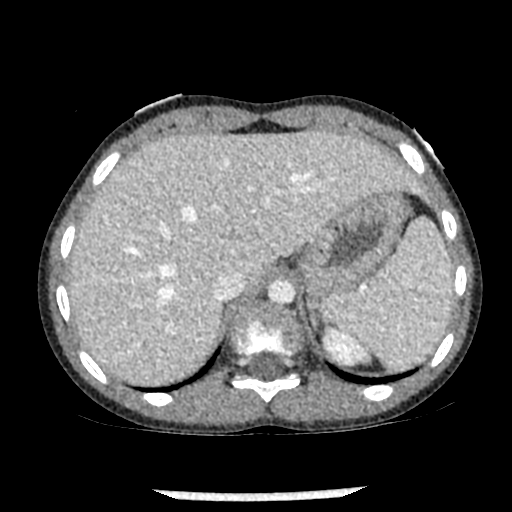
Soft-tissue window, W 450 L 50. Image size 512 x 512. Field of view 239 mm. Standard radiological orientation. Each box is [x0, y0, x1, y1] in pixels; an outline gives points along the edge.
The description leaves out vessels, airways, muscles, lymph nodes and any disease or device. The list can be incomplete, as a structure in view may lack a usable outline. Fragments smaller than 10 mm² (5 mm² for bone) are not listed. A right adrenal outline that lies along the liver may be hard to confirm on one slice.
Transverse CT slice, male aged 7, contrast-enhanced.
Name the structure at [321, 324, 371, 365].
Left kidney.
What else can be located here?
- Liver: outline 306,129 350,136 377,146 416,180 431,205 415,193 397,189 377,190 352,201 300,247 279,257 254,280 250,281 237,271 227,270 212,281 213,297 225,308 213,346 194,372 173,383 157,386 132,385 108,373 88,353 80,339 68,283 70,259 82,215 106,178 140,146 173,134 283,134
- Vertebral canal: [247, 355, 286, 379]
- Stomach: outline 386,191 402,193 412,209 387,258 356,284 335,287 317,296 310,295 295,267 299,253 347,207 372,194
- Left adrenal: [305, 296, 317, 331]
- Spleen: outline 423,215 434,223 449,252 452,267 449,318 441,341 428,357 411,368 392,370 381,362 367,343 326,318 319,305 322,297 333,290 366,291 369,288 367,277 384,265 410,222
- Left lung: [342, 373, 368, 381]
- Bone: [56, 287, 69, 318]; [60, 227, 74, 255]; [80, 353, 105, 381]; [94, 153, 118, 183]; [145, 393, 170, 405]; outline 291,375 294,375 297,378 298,383 294,387 278,391 268,400 264,399 257,392 250,388 239,388 234,385 234,382 236,380 250,378 262,382 270,382 274,380 285,379; [241, 322, 284, 354]; [364, 386, 391, 400]; [400, 144, 423, 172]; [432, 335, 453, 364]; [442, 211, 455, 237]; [454, 267, 465, 294]
- Body surface (skin): outline 189,94 250,102 316,95 342,96 392,114 415,130 431,147 473,234 481,269 481,305 473,337 463,358 428,398 391,421 362,429 304,433 259,427 226,435 192,435 154,431 127,421 95,402 68,375 47,339 38,303 38,269 48,228 75,178 111,132 153,102